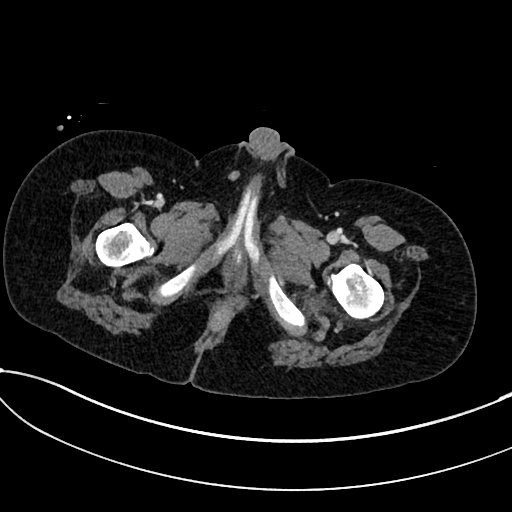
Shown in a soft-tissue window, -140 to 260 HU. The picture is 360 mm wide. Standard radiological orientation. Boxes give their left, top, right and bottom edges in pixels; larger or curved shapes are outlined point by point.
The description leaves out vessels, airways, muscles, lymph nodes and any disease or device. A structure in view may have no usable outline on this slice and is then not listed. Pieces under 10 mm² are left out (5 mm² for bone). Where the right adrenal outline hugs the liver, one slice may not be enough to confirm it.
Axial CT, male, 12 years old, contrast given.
Structures:
Right proximal femur: outline (123, 222) (131, 222) (135, 225) (152, 244) (154, 249) (153, 254) (149, 257) (125, 265) (105, 265) (96, 254) (96, 239) (102, 231)
Left proximal femur: outline (351, 263) (359, 264) (383, 289) (384, 301) (382, 306) (375, 314) (365, 319) (354, 319) (351, 317) (342, 307) (328, 284) (330, 274) (336, 274)
Other bones: outline (192, 266) (193, 269) (189, 277) (180, 289) (169, 295) (162, 294) (161, 288) (164, 284); outline (272, 277) (274, 278) (285, 296) (303, 316) (302, 325) (295, 325) (290, 323) (286, 321) (278, 313) (270, 295) (270, 279)
Outer skin contour: outline (259, 128) (274, 131) (302, 158) (333, 180) (359, 178) (407, 188) (432, 201) (453, 221) (473, 264) (477, 307) (467, 344) (446, 369) (415, 383) (329, 399) (214, 395) (191, 385) (167, 383) (103, 361) (32, 325) (18, 314) (1, 275) (1, 237) (20, 185) (32, 168) (53, 149) (86, 132) (129, 130) (160, 136) (193, 154) (205, 154) (240, 142)